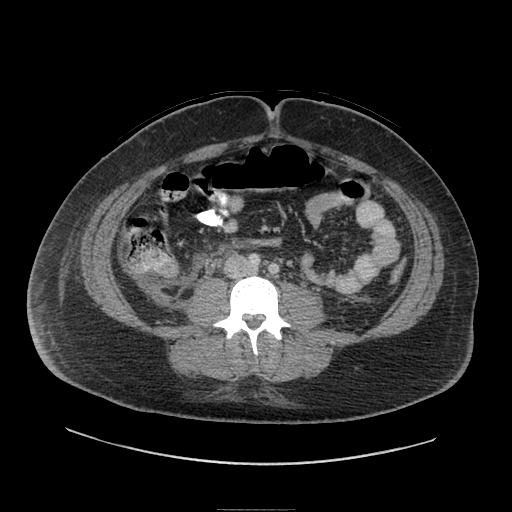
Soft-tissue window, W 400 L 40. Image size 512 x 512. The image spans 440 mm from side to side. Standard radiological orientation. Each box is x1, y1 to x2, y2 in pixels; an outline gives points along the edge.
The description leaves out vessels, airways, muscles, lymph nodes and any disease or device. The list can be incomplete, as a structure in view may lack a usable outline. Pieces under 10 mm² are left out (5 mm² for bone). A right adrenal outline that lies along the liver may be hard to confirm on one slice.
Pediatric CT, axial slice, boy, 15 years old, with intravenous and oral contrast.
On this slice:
| Organ or tissue | Where |
|---|---|
| Large intestine | outline [129, 216, 146, 216, 158, 223, 165, 233, 169, 249, 179, 268, 177, 276, 162, 277, 153, 269, 149, 269, 142, 274, 126, 273, 120, 269, 118, 264, 119, 232, 122, 222]; outline [284, 142, 305, 147, 323, 162, 327, 169, 326, 177, 304, 189, 225, 192, 213, 188, 197, 169, 202, 164, 255, 144]; outline [402, 257, 405, 257, 407, 260, 405, 266, 398, 280, 393, 285, 390, 285, 388, 282, 390, 274]; about 59.8 cm² on this slice |
| Small intestine | outline [175, 170, 186, 172, 192, 176, 199, 174, 214, 191, 220, 194, 242, 196, 244, 203, 235, 217, 237, 229, 233, 232, 224, 232, 219, 226, 206, 225, 199, 222, 195, 215, 199, 211, 205, 210, 209, 202, 193, 185, 189, 187, 183, 199, 167, 204, 168, 221, 166, 224, 159, 210, 161, 181, 168, 172]; outline [351, 177, 368, 184, 370, 198, 384, 208, 384, 218, 393, 224, 395, 238, 401, 248, 396, 260, 382, 269, 363, 288, 353, 293, 341, 293, 309, 280, 300, 268, 300, 259, 310, 252, 314, 256, 311, 268, 315, 272, 327, 273, 335, 270, 341, 275, 358, 257, 372, 250, 371, 228, 357, 223, 352, 203, 335, 205, 324, 210, 321, 223, 316, 229, 309, 224, 304, 208, 313, 196, 331, 190, 340, 180]; about 57.1 cm² on this slice |
| Skeleton | outline [253, 276, 267, 280, 273, 285, 277, 292, 278, 315, 289, 325, 282, 326, 279, 329, 279, 339, 266, 329, 261, 330, 256, 337, 257, 353, 254, 353, 249, 334, 245, 330, 240, 328, 228, 337, 228, 333, 223, 327, 215, 325, 230, 314, 230, 296, 233, 287, 240, 280] with a hole [244, 313, 262, 313, 266, 318, 257, 329, 252, 330, 242, 319] |
| Outer skin contour | outline [227, 94, 248, 94, 269, 104, 298, 96, 360, 110, 394, 129, 438, 174, 463, 215, 475, 249, 479, 273, 471, 356, 464, 372, 452, 386, 396, 411, 352, 421, 228, 423, 130, 409, 70, 385, 44, 364, 30, 334, 26, 294, 42, 238, 66, 196, 101, 158, 145, 124, 187, 104] |